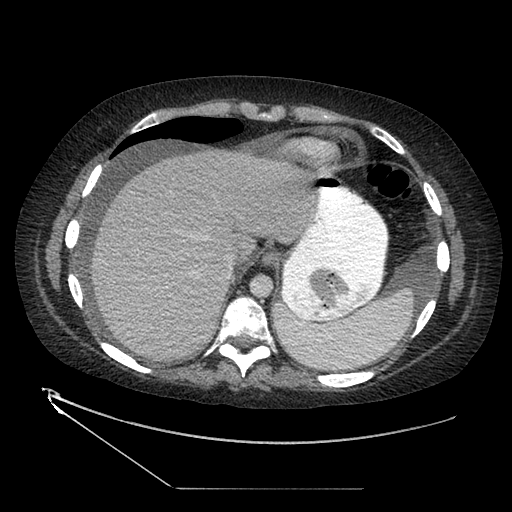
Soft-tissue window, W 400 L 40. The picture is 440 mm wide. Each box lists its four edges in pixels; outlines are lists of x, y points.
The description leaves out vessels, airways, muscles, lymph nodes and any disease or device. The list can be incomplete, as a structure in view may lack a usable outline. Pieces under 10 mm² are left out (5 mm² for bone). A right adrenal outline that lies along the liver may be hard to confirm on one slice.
Axial CT image, 16-year-old boy, IV and oral contrast given.
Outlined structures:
| Label | Position |
|---|---|
| Liver | outline (200, 151) (243, 152) (306, 168) (313, 175) (315, 206) (307, 229) (292, 243) (259, 236) (246, 246) (233, 271) (213, 335) (199, 352) (185, 359) (155, 361) (123, 345) (105, 322) (92, 288) (94, 245) (104, 212) (127, 181) (156, 162) |
| Right lung | outline (190, 116) (198, 116) (201, 118) (233, 118) (239, 121) (241, 130) (238, 133) (216, 141) (190, 141) (181, 137) (156, 137) (138, 141) (122, 149) (119, 148) (129, 136) (137, 132) (170, 120) |
| Spinal canal | left=237, top=334, right=253, bottom=348 |
| Esophagus | left=262, top=252, right=276, bottom=263 |
| Spleen | outline (407, 286) (411, 287) (413, 298) (407, 328) (386, 353) (366, 365) (341, 371) (303, 365) (286, 353) (275, 335) (270, 309) (273, 302) (283, 303) (300, 320) (326, 324) |
| Heart | left=280, top=136, right=340, bottom=169 |
| Stomach | outline (319, 174) (330, 174) (350, 187) (378, 212) (387, 227) (385, 266) (378, 291) (348, 312) (327, 320) (300, 316) (285, 302) (282, 294) (284, 262) (293, 247) (309, 232) (316, 218) |
| Large intestine | left=360, top=162, right=413, bottom=201 |
| Bones | left=65, top=220, right=79, bottom=247; outline (70, 274) (75, 276) (79, 282) (82, 291) (81, 307) (75, 301) (70, 290) (68, 284) (68, 278); outline (98, 165) (101, 166) (101, 172) (89, 193) (83, 196) (82, 192) (88, 178) (94, 168); outline (103, 343) (107, 343) (116, 347) (125, 354) (130, 356) (139, 365) (148, 368) (150, 371) (145, 373) (141, 372) (119, 362) (109, 356) (104, 351) (101, 346); outline (152, 113) (156, 114) (154, 123) (152, 125) (141, 128) (134, 132) (132, 131) (132, 129) (141, 120); outline (242, 297) (252, 299) (263, 311) (267, 330) (273, 344) (268, 343) (266, 339) (254, 338) (243, 332) (239, 335) (228, 335) (219, 344) (228, 343) (241, 354) (248, 354) (260, 345) (266, 346) (269, 349) (269, 355) (254, 361) (246, 369) (243, 376) (238, 365) (232, 359) (220, 353) (220, 347) (218, 345) (208, 354) (205, 354) (214, 343) (217, 344) (219, 342) (216, 339) (220, 331) (229, 324) (229, 321) (224, 317) (226, 309) (232, 302); left=318, top=371, right=372, bottom=387; outline (374, 127) (385, 131) (395, 139) (402, 147) (403, 153) (397, 152) (377, 137) (375, 134) (378, 136) (383, 136) (384, 134) (378, 129) (376, 129) (373, 132) (372, 128); outline (431, 300) (435, 302) (435, 306) (431, 315) (424, 326) (415, 335) (412, 336) (416, 329) (417, 319) (427, 303); outline (424, 183) (429, 184) (437, 196) (441, 207) (440, 214) (436, 213) (432, 209) (423, 189); left=437, top=241, right=449, bottom=271 |
| Skin surface | outline (230, 75) (311, 80) (389, 98) (424, 114) (453, 140) (489, 197) (499, 224) (503, 252) (499, 289) (489, 329) (475, 354) (456, 375) (422, 391) (386, 401) (326, 405) (295, 411) (264, 411) (207, 405) (135, 391) (67, 365) (42, 344) (28, 320) (20, 296) (14, 266) (14, 237) (24, 199) (56, 145) (88, 111) (115, 94) (168, 80) |